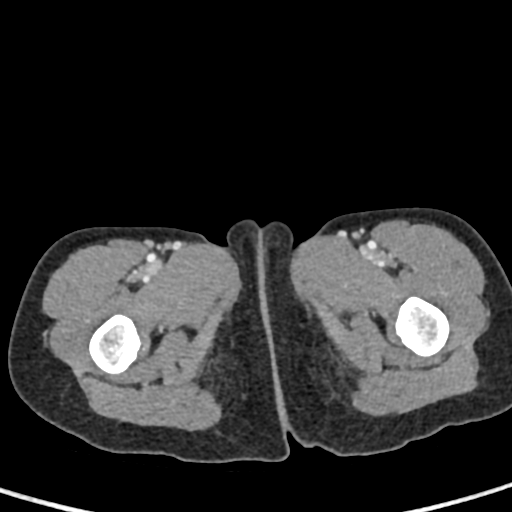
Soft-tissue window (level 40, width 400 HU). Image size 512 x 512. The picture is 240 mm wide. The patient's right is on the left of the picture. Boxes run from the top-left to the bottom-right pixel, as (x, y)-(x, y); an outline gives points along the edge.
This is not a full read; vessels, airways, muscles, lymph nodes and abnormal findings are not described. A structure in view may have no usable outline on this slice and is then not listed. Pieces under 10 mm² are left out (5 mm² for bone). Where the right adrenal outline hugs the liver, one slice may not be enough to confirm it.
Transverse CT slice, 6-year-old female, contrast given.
Structures:
| Organ or tissue | Where |
|---|---|
| Right proximal femur | (89, 314)-(140, 373) |
| Left proximal femur | (396, 297)-(449, 356) |
| Skin surface | outline (404, 207) (433, 208) (459, 217) (484, 239) (510, 274) (509, 412) (452, 427) (404, 447) (373, 455) (348, 457) (299, 448) (269, 463) (208, 464) (113, 453) (93, 447) (36, 414) (12, 383) (8, 346) (22, 293) (43, 254) (72, 232) (101, 226) (158, 226) (218, 238) (240, 222) (259, 221) (278, 223) (296, 234) (307, 235) (345, 214) |